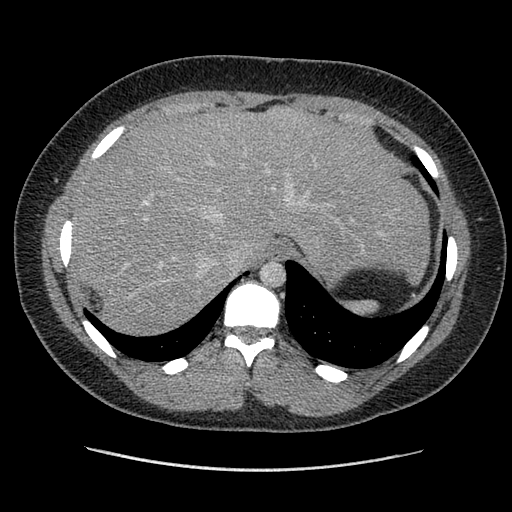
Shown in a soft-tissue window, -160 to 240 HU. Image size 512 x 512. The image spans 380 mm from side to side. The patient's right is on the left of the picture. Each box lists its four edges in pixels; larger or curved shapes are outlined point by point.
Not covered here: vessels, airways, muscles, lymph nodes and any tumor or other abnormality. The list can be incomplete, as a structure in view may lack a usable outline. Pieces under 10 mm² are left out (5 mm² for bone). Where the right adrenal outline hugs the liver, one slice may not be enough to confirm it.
Axial CT image, 14 y, female, IV and oral contrast given.
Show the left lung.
Outline (288, 261) (297, 263) (344, 310) (368, 320) (388, 318) (413, 308) (434, 285) (442, 262) (445, 269) (437, 300) (420, 327) (379, 363) (368, 367) (347, 367) (309, 353) (290, 329) (286, 318).
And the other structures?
- Liver: outline (204, 105) (246, 112) (282, 106) (333, 118) (370, 134) (427, 206) (430, 250) (419, 281) (414, 284) (398, 271) (360, 269) (328, 286) (297, 244) (288, 236) (276, 233) (259, 245) (245, 266) (201, 309) (173, 327) (152, 335) (138, 336) (119, 331) (100, 319) (97, 314) (99, 298) (71, 273) (73, 211) (79, 188) (104, 153) (122, 135) (147, 118) (162, 112)
- Right lung: outline (223, 292) (225, 292) (225, 298) (221, 310) (205, 336) (184, 355) (172, 359) (147, 361) (133, 357) (113, 345) (88, 317) (91, 315) (110, 330) (124, 336) (134, 338) (161, 336) (188, 323)
- Spinal canal: left=241, top=326, right=259, bottom=343
- Esophagus: left=265, top=244, right=290, bottom=262
- Spleen: left=341, top=300, right=378, bottom=314
- Bones: left=59, top=221, right=72, bottom=264; outline (85, 321) (87, 321) (105, 339) (114, 353) (114, 357) (109, 355) (100, 348) (89, 336) (84, 327) (83, 323); outline (120, 127) (122, 127) (123, 129) (111, 145) (101, 155) (93, 157) (92, 154) (98, 144) (110, 132); left=163, top=358, right=187, bottom=374; left=224, top=283, right=278, bottom=327; outline (229, 335) (236, 336) (239, 340) (248, 346) (261, 341) (264, 338) (272, 339) (274, 341) (274, 344) (270, 348) (264, 348) (259, 351) (254, 356) (251, 363) (248, 365) (243, 354) (237, 348) (227, 346) (225, 344) (225, 340); left=316, top=365, right=346, bottom=382; outline (425, 326) (427, 328) (427, 333) (420, 344) (405, 359) (399, 361) (398, 359) (405, 345); outline (417, 147) (426, 152) (432, 159) (438, 172) (436, 176) (433, 176) (428, 171) (418, 156) (415, 149); left=446, top=238, right=457, bottom=279
- Skin surface: outline (215, 54) (334, 60) (383, 70) (413, 84) (431, 97) (469, 142) (489, 180) (501, 213) (507, 246) (505, 274) (495, 314) (482, 342) (465, 366) (434, 394) (403, 409) (329, 431) (203, 431) (144, 419) (107, 405) (73, 381) (41, 343) (22, 307) (14, 265) (16, 207) (35, 161) (65, 122) (116, 80) (159, 62)